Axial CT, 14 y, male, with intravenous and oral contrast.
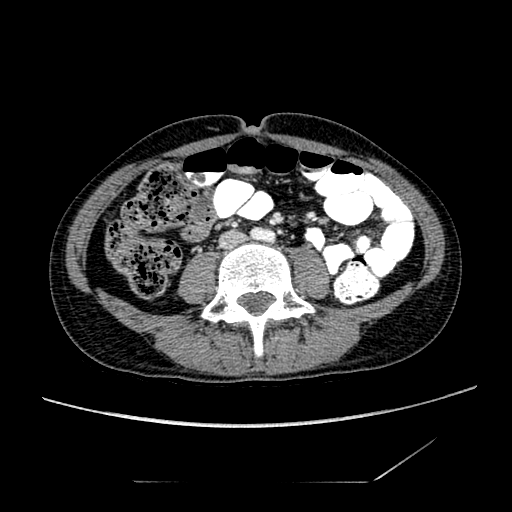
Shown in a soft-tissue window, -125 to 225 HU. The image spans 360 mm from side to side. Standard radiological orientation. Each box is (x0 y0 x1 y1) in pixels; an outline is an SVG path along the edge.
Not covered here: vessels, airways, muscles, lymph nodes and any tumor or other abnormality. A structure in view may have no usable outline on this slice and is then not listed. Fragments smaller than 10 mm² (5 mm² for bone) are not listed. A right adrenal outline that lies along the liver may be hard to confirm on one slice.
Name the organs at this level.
Large bowel and small bowel.
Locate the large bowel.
Outline M166 160L179 163L183 175L193 186L194 194L187 204L181 225L156 234L159 239L175 240L181 258L167 287L157 296L144 299L131 288L126 275L108 261L104 235L110 222L120 218L124 202L137 194L144 175Z; (332 256 379 303).
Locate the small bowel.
Outline M250 136L340 158L377 176L404 202L414 217L415 229L408 253L383 277L377 276L359 254L348 257L331 276L320 255L303 237L308 226L319 228L331 243H336L350 240L360 233L368 234L377 242L387 225L380 217L382 210L377 206L356 225L331 219L323 207L326 196L317 193L314 183L299 171L282 175H271L265 171L254 174L225 172L222 180L233 178L252 184L271 197L273 207L256 220L238 214L228 215L216 220L204 239L184 241L181 229L196 194L195 186L182 168L184 157Z.
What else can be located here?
- Bone: outline M260 245L272 248L284 257L293 291L313 311L277 320L269 317L264 323L262 351L258 355L254 350L253 333L248 321H212L202 314L216 296L219 269L224 258L241 246Z with a hole M260 289L272 293L276 300L261 315L253 316L236 299L243 293Z
- Body surface (skin): outline M280 112L326 118L358 132L411 170L439 198L457 233L461 254L457 299L439 334L420 352L386 367L289 381L198 383L171 378L161 381L162 377H145L110 369L87 357L70 339L58 318L48 275L56 229L74 198L109 163L164 126L210 114L235 116L253 124Z